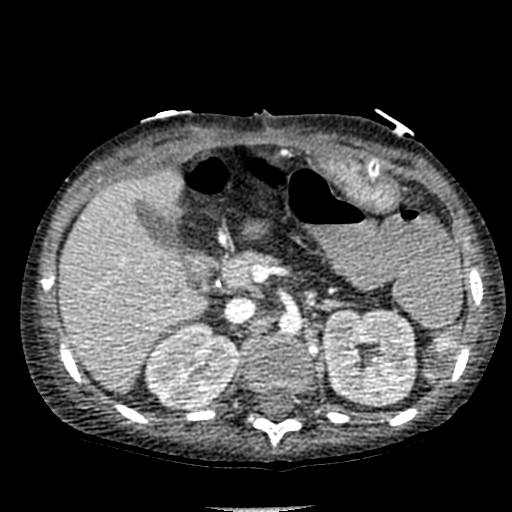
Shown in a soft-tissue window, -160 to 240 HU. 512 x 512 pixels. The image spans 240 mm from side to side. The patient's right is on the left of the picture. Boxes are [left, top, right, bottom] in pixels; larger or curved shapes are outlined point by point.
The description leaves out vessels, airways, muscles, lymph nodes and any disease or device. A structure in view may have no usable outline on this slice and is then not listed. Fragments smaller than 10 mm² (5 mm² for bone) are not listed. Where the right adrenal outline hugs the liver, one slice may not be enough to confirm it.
Pediatric CT, axial slice, 4-year-old boy, contrast-enhanced.
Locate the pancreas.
Outline 245,250 255,250 267,254 275,258 278,262 273,266 268,266 259,262 253,264 249,268 249,273 253,284 245,289 235,291 229,289 224,284 224,268 226,263 233,256.
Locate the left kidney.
Outline 343,309 351,309 360,316 369,311 384,310 401,316 411,326 415,374 409,392 401,400 380,405 357,403 342,397 332,387 324,360 324,331 331,314.
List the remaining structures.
- Spinal canal: [261, 391, 292, 419]
- Liver: outline 172,168 178,169 182,178 177,216 171,216 145,197 132,200 131,215 151,244 179,257 185,276 204,297 206,306 200,314 166,328 151,346 131,388 126,393 118,393 104,387 91,375 68,339 58,297 60,260 77,218 100,191 126,178
- Gallbladder: [132, 199, 180, 249]
- Spleen: outline 458,321 461,324 461,333 451,364 446,373 438,381 429,383 422,376 422,355 424,349 438,335
- Stomach: [242, 219, 269, 239]; outline 325,146 360,154 386,171 394,179 400,192 399,203 395,210 385,214 371,212 346,197 314,162 314,151
- Duodenum: [188, 253, 217, 280]
- Large intestine: [184, 155, 232, 196]; outline 249,154 268,159 284,172 301,166 317,170 338,196 378,220 407,208 433,214 451,236 461,261 463,305 455,320 432,330 418,323 397,304 392,295 392,282 371,292 363,292 350,285 288,212 282,190 249,171 244,160
- Right kidney: outline 194,323 204,323 216,334 228,337 237,348 238,363 226,387 207,405 193,409 167,407 147,387 147,363 160,342
- Skeleton: [42, 276, 53, 288]; [61, 345, 79, 380]; [117, 405, 146, 422]; [188, 410, 213, 419]; outline 253,413 260,414 273,424 279,424 291,419 297,421 300,424 300,426 298,429 286,431 274,444 266,431 255,427 248,421 250,414; [328, 412, 347, 423]; [390, 409, 415, 425]; [453, 350, 468, 380]; [469, 269, 482, 303]
- Outer skin contour: outline 175,110 232,115 345,114 370,118 403,128 447,168 487,226 507,292 505,312 487,363 467,398 449,418 425,432 370,451 304,461 258,463 204,461 157,453 84,433 54,412 30,374 20,333 22,281 38,224 60,185 92,150 150,116